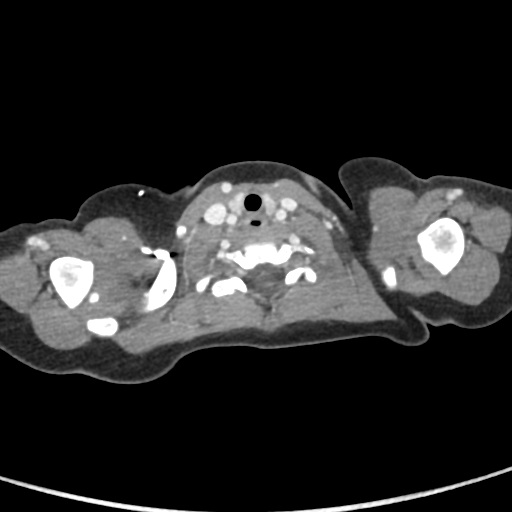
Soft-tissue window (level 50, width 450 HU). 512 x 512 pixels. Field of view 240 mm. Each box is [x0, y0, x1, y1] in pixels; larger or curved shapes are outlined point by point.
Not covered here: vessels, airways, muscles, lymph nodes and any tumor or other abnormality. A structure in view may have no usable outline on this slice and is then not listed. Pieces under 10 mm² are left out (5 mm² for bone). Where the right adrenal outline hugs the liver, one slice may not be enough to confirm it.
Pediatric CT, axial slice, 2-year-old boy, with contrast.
Outlined structures:
- Spinal canal: [247, 265, 281, 293]
- Esophagus: [244, 215, 268, 229]
- Bones: [50, 256, 93, 308]; [87, 318, 117, 335]; outline 168,256 173,261 175,266 176,281 174,291 170,298 163,305 152,310 148,310 148,299 151,294 150,289 159,273 164,260; [196, 276, 210, 291]; [212, 277, 246, 296]; outline 293,235 298,239 298,246 309,248 313,252 308,253 304,250 296,249 283,263 274,264 265,261 257,263 252,268 248,269 244,269 231,259 229,260 226,257 218,256 220,252 223,252 225,254 232,253 238,250 243,255 245,253 244,248 250,244 270,242 278,250 283,244 292,246 293,244 290,239; [285, 267, 316, 284]; [383, 267, 396, 286]; [417, 218, 464, 274]
- Skin surface: outline 368,156 389,160 427,177 463,176 510,186 510,315 481,327 432,325 426,338 413,345 368,336 275,349 215,347 194,353 163,375 141,383 113,383 83,375 49,373 1,353 1,228 52,218 68,221 91,196 105,188 145,184 173,192 216,168 248,160 279,162 307,172 347,201 339,173 348,162